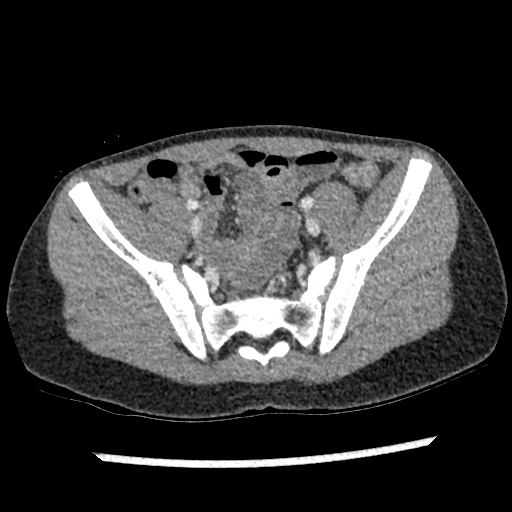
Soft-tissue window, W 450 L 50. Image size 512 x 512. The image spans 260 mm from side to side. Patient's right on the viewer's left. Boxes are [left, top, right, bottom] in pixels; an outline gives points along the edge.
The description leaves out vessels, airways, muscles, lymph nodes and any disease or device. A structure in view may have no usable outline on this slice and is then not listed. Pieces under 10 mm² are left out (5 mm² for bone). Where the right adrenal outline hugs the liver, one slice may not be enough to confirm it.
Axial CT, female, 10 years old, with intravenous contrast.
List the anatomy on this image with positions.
Small intestine: outline 240,149 281,156 297,156 319,149 331,149 341,154 340,163 331,175 314,180 296,198 295,206 300,217 297,250 270,280 254,288 224,285 219,271 205,262 196,242 202,233 199,212 209,194 203,184 203,175 208,173 220,176 225,189 223,205 213,221 213,239 220,245 226,245 241,236 243,223 236,210 240,197 237,176 243,169 240,166 219,163 193,173 189,177 196,189 192,199 180,197 175,191 149,199 148,190 136,178 152,159 194,164
Large intestine: [128, 182, 150, 203]; outline 350,161 370,161 377,164 380,169 380,175 377,181 373,185 363,188 354,186 340,173 341,167 345,163
Bones: outline 81,181 88,183 114,226 139,252 173,266 177,279 187,290 188,298 194,306 205,348 203,358 194,355 183,343 146,280 100,238 82,215 68,194; outline 332,256 335,269 323,295 317,297 321,305 319,326 307,345 303,345 289,329 280,326 260,337 238,330 215,349 206,337 202,324 204,308 196,302 182,272 182,266 186,265 204,278 209,297 216,306 256,297 298,302 308,288 308,277 314,267; outline 278,342 285,342 287,344 287,352 280,357 271,357 265,364 262,364 256,359 245,358 239,353 239,349 241,347 248,346 253,348 260,354 265,355; outline 412,158 431,164 419,198 405,223 369,265 341,337 329,351 322,353 320,344 325,305 335,285 343,256 367,243 384,222 398,196
Skin surface: outline 255,124 301,125 402,138 423,144 443,157 483,215 509,289 499,332 488,355 469,371 445,383 382,405 346,411 264,409 208,421 145,417 67,391 36,376 19,351 6,299 14,262 24,237 59,181 87,162 161,138 201,129